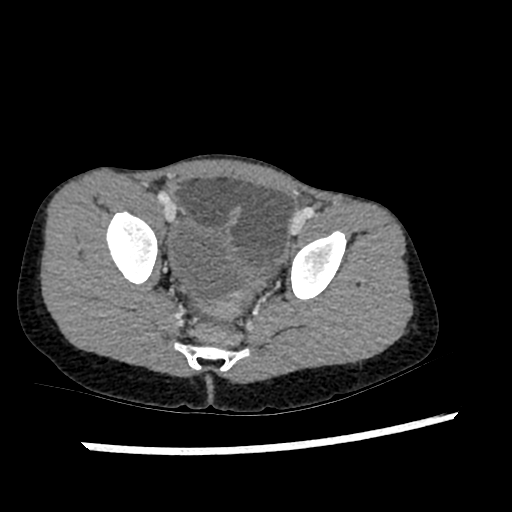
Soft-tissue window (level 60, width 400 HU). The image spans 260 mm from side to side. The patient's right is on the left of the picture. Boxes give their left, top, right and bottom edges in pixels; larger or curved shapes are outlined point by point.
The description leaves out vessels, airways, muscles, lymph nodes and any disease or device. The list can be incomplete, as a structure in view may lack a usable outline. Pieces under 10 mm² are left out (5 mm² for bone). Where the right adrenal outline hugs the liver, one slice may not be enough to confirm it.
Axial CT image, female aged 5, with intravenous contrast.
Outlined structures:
[{"structure": "small bowel", "location": ["outline (197, 174) (239, 176) (297, 196) (311, 197) (312, 203) (299, 209) (292, 218) (287, 258) (270, 276) (258, 275) (239, 257) (222, 233) (190, 220) (164, 187) (168, 180)"]},
{"structure": "bladder", "location": ["outline (181, 215) (194, 224) (223, 236) (238, 258) (254, 273) (242, 289) (220, 303) (208, 307) (195, 303) (182, 287) (169, 261) (168, 233)"]},
{"structure": "rectum", "location": ["left=192, top=321, right=243, bottom=347"]},
{"structure": "uterus with cervix", "location": ["outline (248, 286) (254, 290) (256, 294) (255, 300) (244, 313) (231, 323) (218, 320) (203, 319) (200, 317) (196, 308) (197, 307) (212, 308) (217, 306) (235, 296)"]},
{"structure": "bone", "location": ["outline (118, 212) (127, 212) (142, 220) (151, 229) (157, 242) (154, 265) (148, 277) (141, 283) (134, 283) (126, 278) (110, 253) (106, 234) (112, 218)", "outline (176, 343) (187, 347) (212, 347) (231, 353) (237, 353) (247, 349) (248, 355) (238, 359) (228, 369) (224, 371) (220, 369) (226, 361) (222, 357) (211, 358) (198, 356) (195, 360) (200, 366) (200, 368) (196, 369) (188, 363) (186, 356) (181, 351) (175, 348) (174, 345)", "left=291, top=231, right=346, bottom=299"]},
{"structure": "body surface (skin)", "location": ["outline (209, 154) (260, 160) (318, 188) (366, 198) (389, 210) (404, 227) (415, 248) (435, 303) (437, 335) (428, 355) (410, 370) (364, 391) (339, 396) (307, 409) (254, 414) (215, 409) (162, 410) (121, 403) (88, 391) (62, 373) (29, 340) (18, 314) (18, 280) (24, 249) (32, 222) (44, 199) (61, 183) (88, 170) (154, 168)"]}]